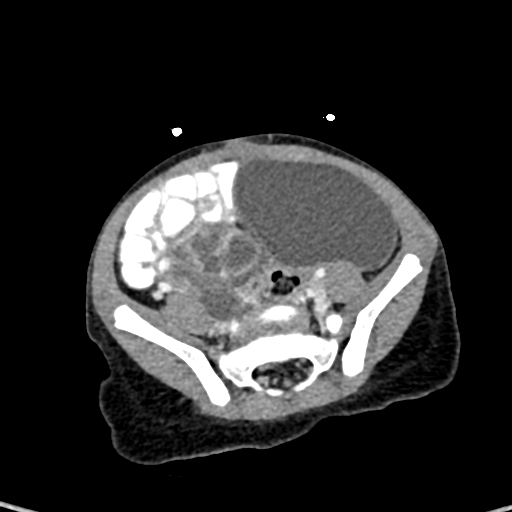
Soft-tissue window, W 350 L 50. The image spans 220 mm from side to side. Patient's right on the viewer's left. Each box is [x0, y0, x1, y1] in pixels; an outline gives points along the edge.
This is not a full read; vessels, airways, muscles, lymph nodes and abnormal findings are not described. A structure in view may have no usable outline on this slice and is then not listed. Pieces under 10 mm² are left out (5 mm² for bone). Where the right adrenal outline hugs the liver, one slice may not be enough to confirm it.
Axial CT, female, 2 years old, contrast given.
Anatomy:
Small intestine: outline 228,158 238,160 230,194 234,221 190,222 165,249 171,258 169,268 158,272 147,287 134,289 128,286 121,277 118,262 124,225 134,206 165,180; 14.7 cm². Urinary bladder at outline 250,156 322,160 343,166 365,180 384,199 396,221 397,242 387,262 370,271 344,262 323,263 302,270 278,265 234,206 236,172; 27.1 cm². Large intestine: [248, 261, 305, 299]; 2.9 cm². The bones are at outline 122,305 126,305 143,320 166,335 199,350 227,390 229,396 227,402 224,405 213,403 195,372 175,353 153,341 116,327 114,312; outline 294,333 315,336 328,342 335,340 337,343 337,350 329,367 321,371 302,389 297,390 296,387 305,382 314,370 313,362 307,357 289,357 257,365 251,371 250,377 260,387 259,390 250,385 237,385 225,375 220,367 221,356 259,338; [261, 306, 295, 320]; [326, 315, 341, 333]; outline 407,254 412,254 418,259 421,270 388,301 376,316 367,339 363,367 356,374 349,376 344,373 342,356 350,340 357,316 387,285. Skin surface: outline 262,133 306,136 344,150 382,172 422,210 441,240 447,261 460,334 456,371 447,384 430,394 328,421 280,445 165,464 135,463 114,447 99,405 104,363 89,334 85,318 86,273 94,242 122,195 142,175 176,151 195,144.